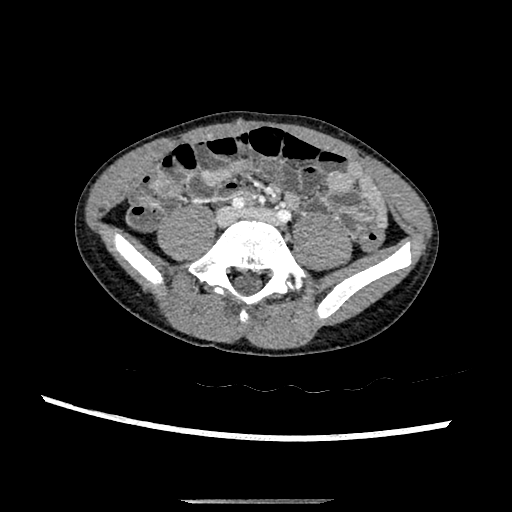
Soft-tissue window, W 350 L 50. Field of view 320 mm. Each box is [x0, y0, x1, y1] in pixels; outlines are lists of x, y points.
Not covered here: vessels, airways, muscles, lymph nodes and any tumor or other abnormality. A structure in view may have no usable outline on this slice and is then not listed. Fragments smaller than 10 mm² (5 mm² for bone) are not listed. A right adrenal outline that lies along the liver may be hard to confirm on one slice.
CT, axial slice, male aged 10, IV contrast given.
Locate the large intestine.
Outline 166,154 172,156 173,162 153,189 153,196 162,206 164,215 154,231 143,234 135,231 126,223 126,211 130,207 127,196 136,182; [359, 224, 385, 252].
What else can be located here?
- Small intestine: outline 262,125 279,127 316,146 356,160 385,200 388,210 385,229 374,222 368,223 354,241 334,218 325,213 294,214 265,181 254,175 246,179 257,193 252,204 238,195 218,202 181,203 173,211 166,211 154,191 174,164 171,152 177,145 232,136
- Bones: outline 117,234 126,240 157,270 161,277 161,280 159,282 154,283 150,281 141,274 118,251 115,242 115,237; outline 241,221 261,221 279,232 293,259 303,271 298,289 284,293 272,292 247,303 241,297 260,291 273,275 271,268 228,266 225,269 226,275 237,295 225,287 221,288 222,293 218,293 215,289 220,288 220,285 201,281 190,271 190,266 203,257 231,225; [240, 311, 247, 320]; outline 407,242 410,245 409,249 411,255 409,265 371,281 354,292 331,314 326,317 320,317 317,311 318,306 338,284 383,261
- Skin surface: outline 228,111 301,115 327,122 380,154 424,196 437,224 435,260 412,303 383,331 349,347 293,356 251,355 203,347 173,337 139,319 110,295 91,273 78,249 74,222 80,196 94,174 118,152 147,136 196,118